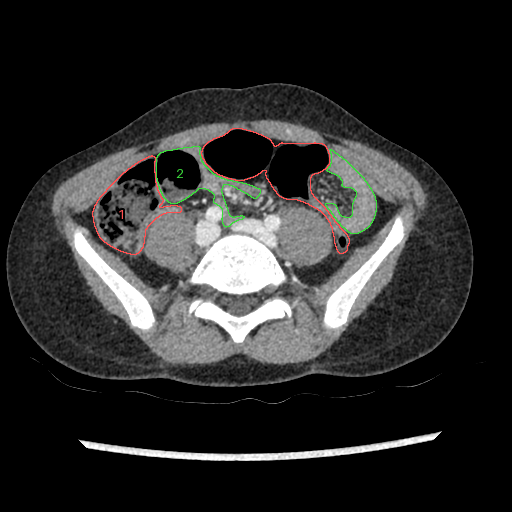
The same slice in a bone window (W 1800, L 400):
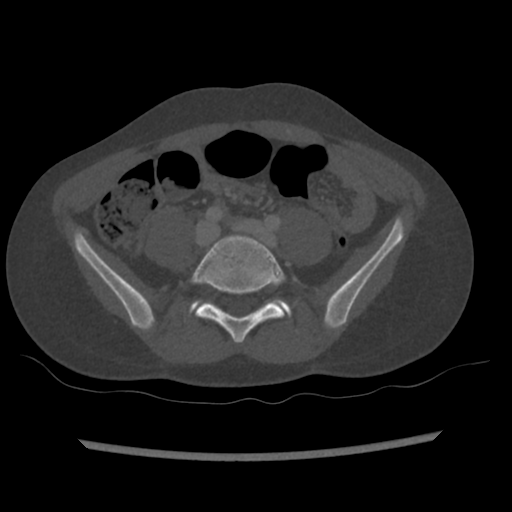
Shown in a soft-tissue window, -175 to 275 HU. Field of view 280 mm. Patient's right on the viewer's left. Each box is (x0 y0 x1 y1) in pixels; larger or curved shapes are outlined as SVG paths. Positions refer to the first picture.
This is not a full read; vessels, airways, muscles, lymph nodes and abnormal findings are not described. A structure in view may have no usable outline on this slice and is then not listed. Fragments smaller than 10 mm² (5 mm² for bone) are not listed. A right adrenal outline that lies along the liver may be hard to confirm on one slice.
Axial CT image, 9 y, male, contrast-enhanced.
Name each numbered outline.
1: large intestine
2: small intestine
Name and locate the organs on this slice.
| Label | Position |
|---|---|
| Small intestine | outline M192 146L200 147L201 160L217 176L260 189L259 195L253 198L231 185H223L221 191L229 214L233 217L242 215L244 216L242 219L229 226H224L221 219L222 209L213 202L214 195L204 188H199L177 203H170L163 197L156 178L157 155L165 150Z; outline M329 149L345 159L364 178L375 196L376 211L374 218L367 228L358 233H350L342 227L325 205V203H333L342 216L349 217L352 214V203L356 195V192L352 188L341 185L342 181L337 175L326 170L331 162Z |
| Large intestine | outline M151 155L155 157V181L163 199L159 206L177 205L181 207V211L167 212L157 217L145 230L141 250L136 254H130L110 246L99 237L92 211L99 197L123 172Z; outline M232 128L261 134L275 146L281 142H315L326 146L329 164L311 176L310 189L347 234L349 243L345 252L337 251L326 217L307 203L279 196L266 178L265 170L253 177L235 180L217 174L205 163L201 155L203 146Z |
| Bones | outline M77 230L81 232L94 251L147 300L154 318L150 327L142 329L132 325L128 313L117 296L75 248L74 234Z; outline M274 299L284 301L290 307L291 314L288 316L286 313L282 317L270 318L258 323L246 334L241 342H235L231 335L217 322L211 319L198 317L195 315L194 310L191 312L189 311L190 305L196 300H200L202 302H210L230 315L241 317L255 311L268 301Z; outline M237 234L248 236L263 244L274 256L284 279L276 285L270 283L256 291L244 293L221 291L208 283L191 281L193 273L207 251L218 240Z; outline M398 217L401 219L403 226V237L401 241L386 255L364 284L348 312L345 323L335 328L327 326L324 322V316L329 297L376 252Z |
| Skin surface | outline M272 83L301 86L325 96L382 136L421 158L449 187L469 229L472 273L464 307L446 337L425 355L385 373L362 377L317 374L247 387H208L168 379H103L74 371L46 354L20 321L6 275V253L12 227L37 181L62 160L99 142L174 96L203 88H243Z |